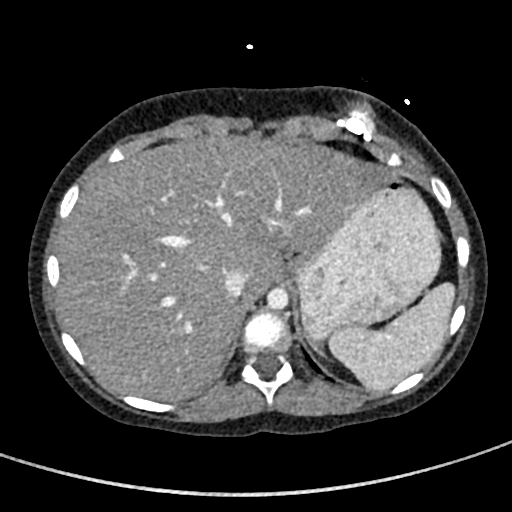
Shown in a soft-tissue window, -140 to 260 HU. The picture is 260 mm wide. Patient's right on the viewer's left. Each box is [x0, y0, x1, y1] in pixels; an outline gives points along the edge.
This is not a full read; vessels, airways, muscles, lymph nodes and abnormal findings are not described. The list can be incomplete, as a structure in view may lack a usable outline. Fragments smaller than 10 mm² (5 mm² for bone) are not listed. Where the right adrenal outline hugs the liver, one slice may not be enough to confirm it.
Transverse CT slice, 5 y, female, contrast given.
Structures:
The liver is at outline 222,136 309,141 386,166 390,177 364,197 294,273 271,283 249,301 237,320 225,358 207,388 195,395 173,400 150,399 128,393 114,386 94,368 72,334 59,267 64,229 83,188 102,170 134,154 165,144. Spinal canal: outline 265,349 272,350 276,354 279,361 279,369 271,377 263,377 259,375 255,369 256,360 261,351. Stomach at outline 394,180 403,180 413,186 433,219 441,247 437,272 413,301 391,316 371,325 341,326 334,329 327,339 314,341 302,323 296,274 367,197. Spleen at outline 445,282 451,282 454,289 443,339 422,365 397,383 370,389 331,350 329,339 335,331 349,327 380,330 417,306. Skeleton: [47, 256, 58, 285]; [60, 186, 77, 217]; [62, 334, 83, 363]; [110, 149, 123, 161]; outline 128,396 146,399 171,407 164,411 152,411 142,409 129,404 124,399; outline 285,362 289,364 292,374 287,381 283,382 276,388 272,394 272,400 270,403 268,402 266,395 256,385 246,381 242,375 244,368 247,365 249,365 255,371 258,375 258,378 261,381 272,382 276,379 277,373 282,368; outline 261,314 270,314 272,317 275,317 279,320 282,324 282,329 279,332 280,335 273,344 259,346 255,343 249,343 247,341 247,325 256,316 259,316; [388, 154, 399, 165]; [392, 374, 422, 393]; [432, 179, 450, 207]; [450, 306, 464, 333]; [457, 238, 468, 265]. Outer skin contour at outline 301,86 352,88 385,102 426,136 461,182 477,215 487,258 483,314 464,361 440,391 414,409 320,435 262,433 237,439 197,438 127,425 99,412 73,390 55,366 42,342 30,305 30,243 38,214 57,175 103,125 148,98 209,87.